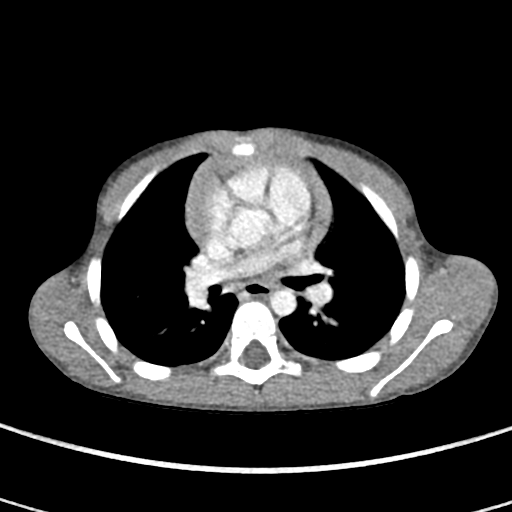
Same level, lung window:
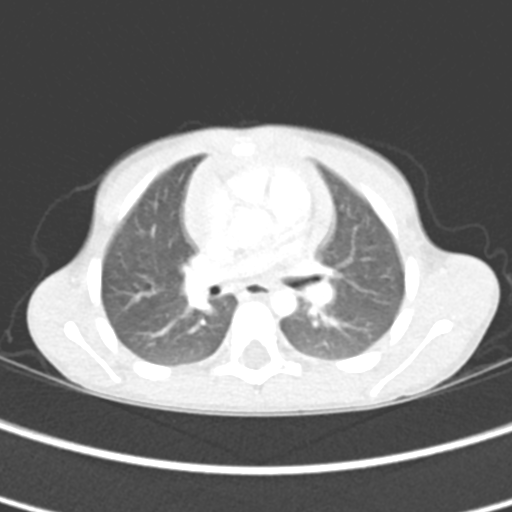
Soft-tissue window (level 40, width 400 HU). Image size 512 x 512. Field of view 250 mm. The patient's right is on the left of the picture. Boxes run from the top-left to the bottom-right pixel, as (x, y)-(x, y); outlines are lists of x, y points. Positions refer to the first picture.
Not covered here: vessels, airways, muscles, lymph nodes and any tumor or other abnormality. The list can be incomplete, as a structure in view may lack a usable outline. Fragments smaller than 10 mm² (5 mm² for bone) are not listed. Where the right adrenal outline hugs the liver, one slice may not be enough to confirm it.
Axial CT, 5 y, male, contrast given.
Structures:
Right lung: outline (199, 154) (203, 158) (187, 183) (182, 211) (183, 227) (195, 247) (194, 254) (181, 266) (181, 290) (187, 300) (185, 313) (195, 309) (210, 314) (213, 311) (209, 301) (213, 286) (218, 287) (219, 296) (231, 294) (237, 303) (225, 336) (210, 355) (174, 365) (154, 363) (130, 350) (110, 324) (102, 304) (102, 262) (115, 232) (154, 180) (177, 162)
Thymus: outline (257, 153) (275, 153) (300, 158) (314, 169) (331, 203) (330, 222) (324, 233) (319, 239) (313, 234) (316, 219) (315, 202) (310, 186) (302, 173) (279, 159) (259, 158) (232, 170) (210, 189) (204, 206) (203, 247) (200, 247) (192, 237) (185, 218) (188, 192) (196, 170) (202, 162) (212, 156) (246, 157)
Heart: outline (261, 160) (281, 162) (302, 176) (310, 194) (310, 212) (303, 244) (292, 258) (243, 275) (219, 265) (206, 253) (205, 213) (208, 198) (217, 184) (239, 168)
Esophagus: (241, 280)-(272, 297)
Spinal canal: (242, 341)-(268, 367)
Left lung: outline (320, 165) (340, 177) (367, 201) (391, 234) (403, 266) (403, 298) (389, 328) (361, 352) (331, 359) (298, 350) (280, 328) (280, 321) (301, 305) (311, 317) (314, 327) (321, 323) (339, 326) (339, 322) (326, 313) (326, 306) (335, 296) (331, 281) (340, 275) (318, 256) (332, 234) (336, 219) (332, 196) (318, 168)
Skeleton: outline (69, 321) (75, 324) (83, 340) (107, 364) (108, 367) (119, 378) (119, 381) (113, 380) (106, 370) (90, 353) (65, 334) (64, 326); (87, 260)-(100, 301); (96, 318)-(116, 351); outline (154, 171) (155, 172) (153, 176) (144, 188) (124, 214) (121, 217) (119, 217) (121, 206) (127, 196) (147, 175); (134, 362)-(169, 380); outline (249, 302) (259, 302) (268, 309) (274, 323) (275, 330) (272, 334) (275, 336) (277, 351) (284, 361) (299, 365) (299, 374) (280, 371) (258, 384) (247, 382) (232, 374) (220, 375) (214, 371) (217, 367) (231, 361) (234, 317) (238, 309) with a hole (253, 338) (258, 339) (266, 347) (271, 357) (271, 361) (258, 370) (247, 368) (237, 362) (243, 348); (233, 143)-(253, 155); (337, 352)-(379, 372); outline (363, 186) (367, 187) (376, 194) (389, 209) (395, 221) (397, 235) (394, 233) (368, 199) (363, 191); outline (442, 319) (446, 319) (452, 323) (451, 329) (432, 338) (400, 372) (388, 380) (374, 396) (371, 395) (370, 392) (372, 389) (382, 379) (397, 369) (425, 339) (432, 326) (437, 321); outline (405, 309) (412, 310) (410, 322) (401, 337) (392, 343) (391, 329) (399, 315); (406, 258)-(418, 299)
Outer skin contour: outline (266, 126) (333, 136) (378, 156) (402, 178) (429, 240) (442, 250) (476, 260) (491, 273) (497, 289) (495, 307) (469, 356) (442, 381) (414, 395) (340, 407) (274, 411) (226, 411) (151, 403) (95, 391) (64, 374) (44, 354) (34, 338) (28, 316) (30, 305) (36, 291) (69, 264) (86, 244) (94, 222) (98, 195) (110, 173) (133, 154) (163, 140) (204, 130) (235, 131)